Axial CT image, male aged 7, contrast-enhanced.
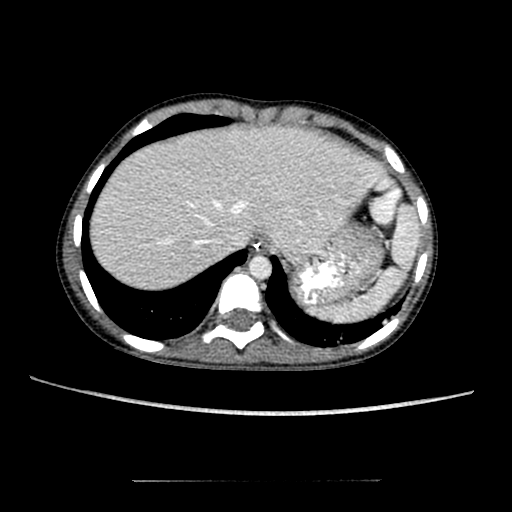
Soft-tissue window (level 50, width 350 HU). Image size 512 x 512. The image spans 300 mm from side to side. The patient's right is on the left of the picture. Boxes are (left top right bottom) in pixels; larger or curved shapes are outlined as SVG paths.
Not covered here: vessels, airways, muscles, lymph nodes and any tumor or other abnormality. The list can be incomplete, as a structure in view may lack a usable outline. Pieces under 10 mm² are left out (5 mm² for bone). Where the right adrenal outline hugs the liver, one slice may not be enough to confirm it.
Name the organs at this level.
Right lung, liver, spinal canal, esophagus, left lung, stomach, spleen and large intestine.
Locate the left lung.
Outline M274 257L285 274L287 291L295 305L304 314L319 322L330 325L357 324L366 320H373L389 310L395 309L376 324L374 331L357 341L349 342L341 336L334 345H312L300 341L279 323L266 301V289L272 274V259Z.
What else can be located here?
Right lung: outline M178 114L220 116L228 122L151 141L122 158L101 186L86 219L91 253L99 266L116 281L143 292L177 288L241 250L245 253V260L221 280L213 301L191 330L176 337L149 339L120 326L100 304L84 268L83 223L96 185L122 149L133 138Z
Liver: outline M238 127H290L314 132L351 148L382 167L383 171L346 221L296 264L289 263L273 240L263 231H258L244 245L195 275L162 289L136 287L108 272L96 256L90 227L96 202L120 164L138 150L164 140Z
Spinal canal: (227 308 252 331)
Esophagus: (249 240 271 254)
Stomach: outline M354 220L381 241L383 257L379 266L366 281L343 297L320 305L300 303L290 285L292 273L334 234Z
Spleen: outline M401 202L410 204L415 209L418 224L417 246L411 266L391 298L375 313L354 321L334 322L311 315L307 311L309 308L330 306L351 300L371 288L387 267L399 266L390 250L398 207Z
Large intestine: (369 175 403 226)
Bones: (73 215 81 245); (80 271 99 310); (87 164 103 191); outline M126 335H131L145 340L154 341L161 344L162 347L155 351H145L128 343L124 338V336Z; (134 120 151 134); outline M257 322L261 323L263 327V332L256 338L247 342L241 348L238 347L231 340L222 336H215L207 342L204 341V336L219 325H222L233 331L246 332Z; (219 274 259 313); (270 324 292 342); outline M394 319H397L398 322L396 326L385 337L367 347H359L367 338Z; (386 148 403 172); (415 253 426 281); (417 197 427 223)
Skin surface: outline M205 92L258 100H306L339 108L377 128L411 164L427 192L435 216V273L412 322L382 352L352 365L302 371L182 367L142 359L110 346L77 314L62 286L56 264L58 231L74 190L103 148L135 116L166 100Z